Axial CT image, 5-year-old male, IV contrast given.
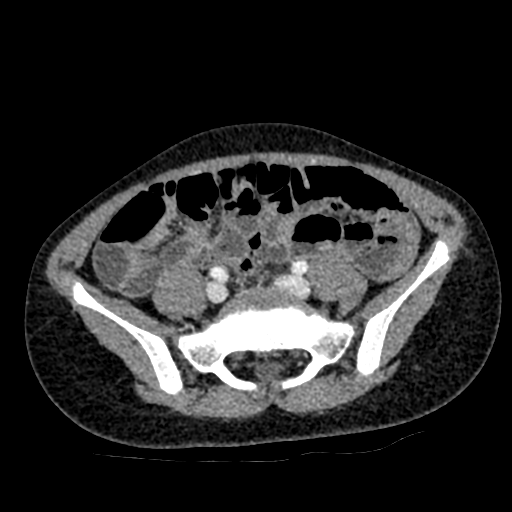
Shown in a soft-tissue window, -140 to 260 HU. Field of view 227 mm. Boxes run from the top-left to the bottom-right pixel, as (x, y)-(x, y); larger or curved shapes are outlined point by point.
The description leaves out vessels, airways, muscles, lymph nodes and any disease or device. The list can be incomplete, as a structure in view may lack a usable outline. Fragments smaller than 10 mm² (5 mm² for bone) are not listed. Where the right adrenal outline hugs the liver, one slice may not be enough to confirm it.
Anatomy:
[{"structure": "small intestine", "location": ["outline (251, 161) (294, 166) (353, 165) (375, 175) (407, 203) (421, 224) (422, 238) (413, 262) (401, 276) (376, 281) (361, 273) (341, 255) (321, 253) (294, 259) (289, 272) (266, 280) (257, 271) (265, 237) (261, 229) (256, 229) (247, 235) (244, 252) (229, 268) (221, 265) (205, 269) (172, 265) (159, 276) (149, 292) (138, 297) (114, 293) (100, 284) (91, 259) (94, 245) (139, 243) (167, 215) (165, 198) (146, 186) (163, 179) (236, 167)"], "area": "54.3 cm²"},
{"structure": "large intestine", "location": ["(99, 189)-(166, 243)", "outline (258, 231) (261, 231) (263, 241) (257, 257) (254, 273) (251, 276) (239, 275) (236, 272) (235, 265) (248, 249) (249, 236)"], "area": "6.1 cm²"},
{"structure": "bones", "location": ["outline (76, 282) (80, 283) (86, 292) (107, 310) (128, 323) (158, 336) (164, 342) (181, 381) (181, 388) (176, 393) (168, 393) (160, 387) (149, 356) (131, 333) (103, 313) (80, 304) (74, 299) (73, 287)", "outline (290, 306) (307, 316) (315, 314) (328, 322) (348, 324) (353, 331) (344, 353) (299, 385) (284, 388) (282, 383) (301, 375) (312, 361) (310, 352) (303, 348) (246, 349) (228, 353) (222, 360) (223, 365) (235, 378) (255, 385) (254, 389) (238, 389) (211, 371) (197, 369) (178, 346) (181, 337) (203, 332) (229, 314)", "outline (438, 241) (443, 242) (447, 246) (447, 261) (426, 277) (399, 305) (385, 332) (377, 367) (371, 373) (363, 374) (357, 368) (357, 358) (368, 321) (393, 303) (416, 280) (431, 257)"]},
{"structure": "skin surface", "location": ["outline (258, 122) (296, 124) (332, 134) (443, 184) (469, 204) (489, 237) (500, 282) (499, 322) (485, 362) (468, 386) (438, 409) (413, 421) (384, 429) (245, 447) (174, 450) (134, 448) (94, 435) (77, 425) (53, 403) (42, 388) (28, 356) (24, 331) (26, 293) (40, 248) (76, 210) (170, 146) (213, 128)"]}]